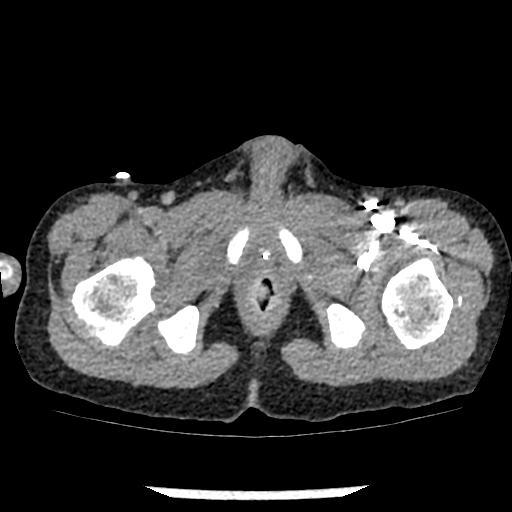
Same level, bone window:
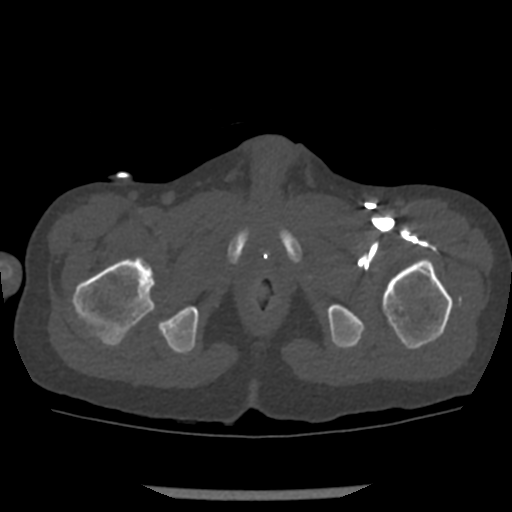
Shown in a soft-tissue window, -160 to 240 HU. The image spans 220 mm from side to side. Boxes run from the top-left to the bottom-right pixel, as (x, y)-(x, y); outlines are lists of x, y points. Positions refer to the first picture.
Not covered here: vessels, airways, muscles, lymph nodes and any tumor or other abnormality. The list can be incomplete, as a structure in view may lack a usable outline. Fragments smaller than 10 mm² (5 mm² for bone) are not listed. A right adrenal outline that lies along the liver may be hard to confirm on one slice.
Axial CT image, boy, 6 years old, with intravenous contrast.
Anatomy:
- Rectum: (249, 272)-(278, 318)
- Right proximal femur: outline (136, 257) (144, 259) (153, 270) (155, 283) (149, 294) (154, 307) (127, 330) (120, 342) (113, 345) (103, 343) (77, 316) (74, 309) (75, 288) (80, 282) (109, 266) (126, 258)
- Left proximal femur: outline (423, 258) (431, 262) (452, 304) (442, 333) (433, 340) (411, 348) (402, 343) (389, 324) (382, 310) (381, 300) (389, 280) (402, 269)
- Other bones: (158, 306)-(199, 353); (228, 228)-(248, 263); (279, 229)-(301, 262); (327, 304)-(364, 348)
- Skin surface: outline (263, 136) (294, 142) (341, 176) (355, 182) (378, 187) (435, 186) (459, 192) (477, 201) (495, 219) (510, 238) (511, 272) (507, 298) (510, 307) (478, 379) (460, 395) (424, 407) (369, 411) (317, 422) (249, 413) (224, 423) (187, 423) (134, 415) (59, 393) (39, 383) (30, 373) (18, 347) (14, 303) (1, 291) (1, 255) (20, 252) (30, 241) (46, 211) (72, 190) (102, 183) (113, 186) (133, 182) (166, 184) (249, 140)